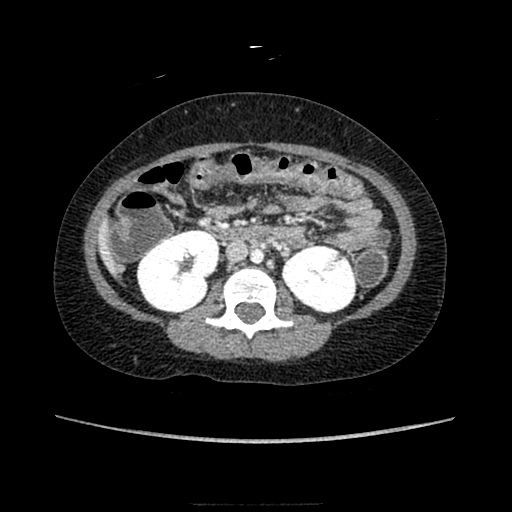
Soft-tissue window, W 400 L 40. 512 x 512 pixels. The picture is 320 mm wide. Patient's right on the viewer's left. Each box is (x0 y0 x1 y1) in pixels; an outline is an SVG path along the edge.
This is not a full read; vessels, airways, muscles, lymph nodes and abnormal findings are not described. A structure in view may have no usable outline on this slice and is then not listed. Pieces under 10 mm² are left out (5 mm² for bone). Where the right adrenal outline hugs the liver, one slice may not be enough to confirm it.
Axial CT image, female, 7 years old, IV contrast given.
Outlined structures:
Liver: outline M104 216L107 217L108 242L113 261L119 275V280H117L107 268L102 259L98 247V231L100 223Z
Large bowel: outline M138 189L146 190L156 198L159 207L175 230L137 260L125 262L116 255L113 249L111 223L122 197L126 193Z; outline M242 150H248L254 156L290 155L322 165L331 164L357 177L363 186V192L359 197L348 198L285 183L226 181L205 190H196L189 185L188 171L199 155H208L220 162Z; (354 248 387 289)
Small bowel: outline M172 161H182L185 165V173L177 188L185 201V205L183 206L176 205L168 198L155 191L134 186L136 178L142 172L154 166Z; outline M252 198L255 200V202L250 210L238 211L227 219H215L207 214V211L214 206H237L245 203L246 201Z; outline M288 194L306 197L322 195L342 201L366 197L373 206L381 211L380 225L389 231V241L385 246L371 245L356 250H346L331 243L328 238L348 229L344 222L346 214L334 206L277 214H265L263 212L267 205L276 203L280 195Z; (271 225 308 248)
Right kidney: outline M191 230L207 232L217 244L216 265L203 278L206 283L204 295L197 304L184 311H169L153 306L145 298L138 282L140 260L164 240Z
Duodenum: (216 226 268 239)
Vertebral canal: (236 303 263 323)
Left kidney: outline M315 245L330 247L338 251L346 259L353 273V296L344 307L335 311H319L304 304L292 293L282 277L284 265L293 255Z
Bone: outline M247 269L259 270L269 277L275 287L274 315L279 320L291 321V325L259 329L248 337L244 331L238 328L228 329L223 325H213L206 321L207 318L219 319L224 315L226 311V302L223 296L224 286L239 273Z with a hole M241 301L259 302L264 307L266 313L255 323L251 325L245 324L233 310L234 306Z
Body surface (skin): outline M227 92L287 94L329 106L379 137L423 183L435 204L445 235V287L439 313L430 331L398 362L354 379L300 386L225 383L192 375L140 379L96 361L66 331L54 296V256L64 213L79 185L115 146L154 116L194 98Z